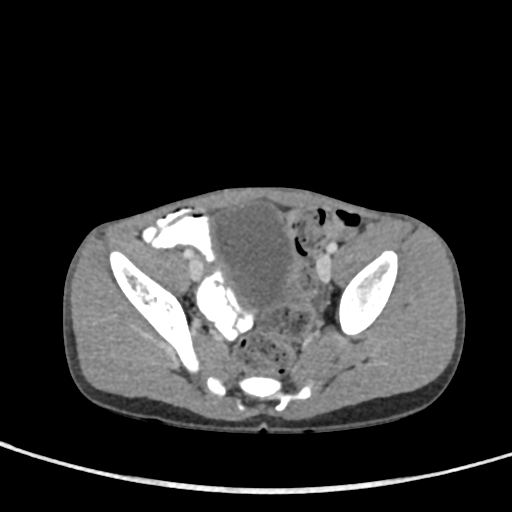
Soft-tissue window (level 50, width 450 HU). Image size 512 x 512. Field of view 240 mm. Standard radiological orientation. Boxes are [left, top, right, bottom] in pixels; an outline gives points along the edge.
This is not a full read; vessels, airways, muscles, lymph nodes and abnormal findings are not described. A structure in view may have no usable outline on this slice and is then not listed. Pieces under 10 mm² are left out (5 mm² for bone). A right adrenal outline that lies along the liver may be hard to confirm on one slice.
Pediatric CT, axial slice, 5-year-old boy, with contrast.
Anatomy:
Small intestine: outline 180,204 194,204 208,210 211,241 227,286 242,310 255,316 254,326 231,341 216,329 196,305 196,288 204,276 204,261 199,252 190,246 158,249 142,239 143,229 152,220. The urinary bladder is at outline 249,200 266,201 276,206 293,245 293,264 288,281 271,301 255,313 242,308 232,293 214,246 210,223 216,211. The large intestine is at outline 310,205 355,212 362,223 350,235 326,244 315,260 321,287 317,315 297,346 295,363 288,376 277,378 245,371 233,360 230,354 232,346 256,327 257,314 281,293 292,277 294,241 279,209 281,206. Bones at outline 115,251 124,255 141,272 177,300 184,313 198,363 195,371 190,370 183,363 175,348 122,291 110,263 110,255; [207, 378, 225, 395]; [240, 377, 279, 397]; outline 307,386 310,390 310,394 308,397 292,397 283,409 276,409 276,407 281,402 281,399 278,396 279,394 283,396 296,396 303,388; outline 385,251 392,251 397,256 396,276 387,301 367,327 356,334 347,334 342,329 339,319 341,297 352,279. Skin surface at outline 263,186 301,189 357,208 403,214 419,220 439,235 455,261 465,312 461,355 443,391 428,406 401,419 315,433 234,433 190,429 119,415 90,401 70,373 62,327 66,275 83,240 102,224 177,200 227,188.